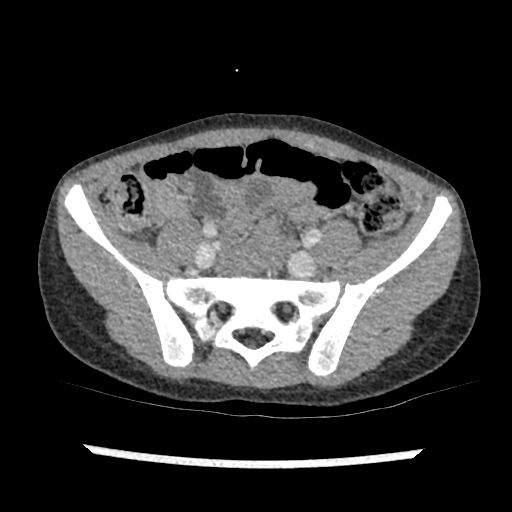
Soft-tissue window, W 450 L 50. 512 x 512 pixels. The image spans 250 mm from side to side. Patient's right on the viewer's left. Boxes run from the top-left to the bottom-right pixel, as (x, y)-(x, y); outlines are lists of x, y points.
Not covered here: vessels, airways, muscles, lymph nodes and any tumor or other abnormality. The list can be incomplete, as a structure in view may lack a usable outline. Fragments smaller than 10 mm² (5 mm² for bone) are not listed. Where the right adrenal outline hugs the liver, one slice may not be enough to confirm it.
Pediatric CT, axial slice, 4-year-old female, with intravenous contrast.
On this slice:
- Large intestine: outline (130, 170) (137, 172) (146, 186) (150, 204) (150, 218) (144, 228) (134, 232) (125, 232) (116, 228) (105, 217) (98, 201) (98, 191) (102, 184) (110, 177); outline (346, 158) (369, 160) (380, 168) (397, 187) (406, 207) (405, 220) (398, 228) (373, 236) (363, 234) (358, 219) (357, 194) (342, 172) (341, 161)
- Small intestine: outline (266, 137) (280, 138) (337, 158) (342, 177) (356, 196) (356, 216) (337, 215) (304, 228) (300, 244) (286, 256) (282, 268) (272, 273) (217, 272) (214, 263) (224, 235) (218, 223) (210, 218) (178, 214) (161, 222) (153, 233) (145, 230) (152, 218) (152, 200) (146, 181) (138, 170) (144, 160) (173, 150) (235, 146)
- Bones: outline (76, 184) (81, 187) (100, 229) (109, 242) (131, 264) (161, 281) (164, 297) (192, 340) (191, 360) (186, 365) (174, 366) (166, 362) (151, 310) (138, 281) (112, 253) (88, 235) (68, 211) (64, 204) (65, 197); outline (197, 277) (337, 281) (340, 291) (335, 305) (312, 319) (312, 329) (301, 349) (272, 352) (252, 367) (238, 352) (215, 344) (217, 332) (234, 315) (235, 307) (231, 303) (218, 299) (209, 305) (204, 316) (209, 329) (214, 332) (202, 339) (195, 327) (198, 318) (172, 301) (166, 293) (171, 278) with a hole (279, 301) (291, 301) (299, 308) (300, 317) (296, 322) (284, 324) (277, 319) (273, 309) with a hole (246, 327) (259, 327) (274, 335) (269, 342) (253, 351) (232, 336) (235, 329); outline (438, 196) (447, 198) (452, 210) (437, 235) (415, 259) (371, 291) (354, 320) (335, 369) (326, 375) (315, 374) (308, 366) (312, 347) (338, 306) (346, 284) (363, 283) (394, 262) (414, 240)
- Skin surface: outline (226, 113) (300, 115) (330, 122) (428, 169) (455, 190) (465, 209) (473, 239) (480, 275) (480, 296) (468, 335) (444, 364) (395, 391) (342, 407) (314, 409) (248, 402) (188, 403) (156, 397) (118, 382) (89, 367) (61, 344) (46, 317) (38, 280) (42, 228) (52, 194) (61, 178) (80, 162) (107, 150) (186, 122)